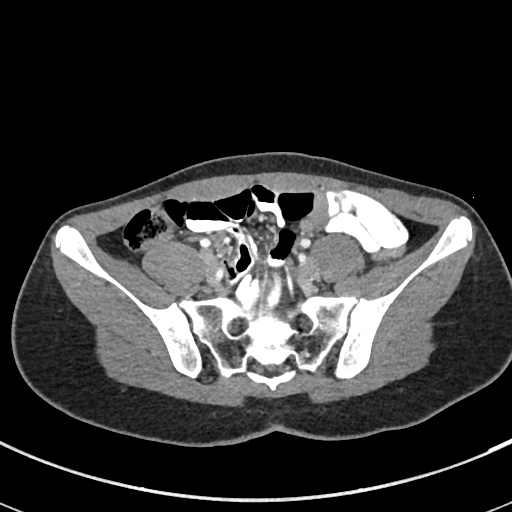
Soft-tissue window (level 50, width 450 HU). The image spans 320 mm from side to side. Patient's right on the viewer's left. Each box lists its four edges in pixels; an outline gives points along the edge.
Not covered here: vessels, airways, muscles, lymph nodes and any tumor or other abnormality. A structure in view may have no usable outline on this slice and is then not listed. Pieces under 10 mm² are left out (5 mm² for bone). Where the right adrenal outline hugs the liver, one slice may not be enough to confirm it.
Axial CT, 16-year-old female, with contrast.
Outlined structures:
[{"structure": "large intestine", "location": ["left=121, top=198, right=187, bottom=254", "outline (404, 244) (406, 246) (404, 253) (396, 259) (388, 262) (377, 262) (371, 259) (370, 255) (375, 251) (396, 248)"]},
{"structure": "small intestine", "location": ["outline (254, 183) (284, 192) (358, 192) (389, 209) (405, 226) (409, 236) (401, 245) (368, 252) (348, 233) (299, 230) (282, 265) (278, 304) (268, 313) (256, 315) (240, 303) (225, 283) (222, 260) (236, 247) (233, 237) (214, 230) (191, 231) (186, 225) (190, 201) (216, 200) with a hole (256, 208) (272, 212) (277, 219) (278, 238) (265, 259) (249, 231) (239, 224)"]},
{"structure": "bones", "location": ["outline (63, 226) (78, 231) (100, 267) (143, 304) (155, 309) (165, 309) (173, 303) (178, 307) (187, 320) (201, 360) (201, 368) (195, 377) (176, 369) (157, 328) (125, 292) (105, 278) (86, 269) (56, 246) (55, 236)", "outline (462, 216) (470, 222) (471, 239) (467, 239) (463, 247) (420, 270) (403, 287) (382, 316) (372, 340) (368, 362) (350, 378) (338, 377) (336, 370) (355, 303) (347, 313) (345, 332) (334, 341) (313, 371) (299, 367) (293, 353) (280, 363) (267, 364) (249, 355) (245, 360) (245, 370) (227, 377) (221, 373) (210, 347) (194, 331) (192, 318) (179, 305) (183, 300) (223, 297) (253, 314) (253, 321) (269, 313) (292, 330) (307, 332) (313, 327) (313, 322) (301, 310) (301, 305) (309, 298) (353, 296) (358, 301) (389, 294) (428, 258) (450, 222) with a hole (238, 315) (249, 320) (249, 327) (245, 332) (231, 336) (226, 326)", "outline (291, 371) (295, 372) (294, 375) (287, 381) (280, 382) (273, 390) (263, 382) (254, 381) (247, 374) (248, 372) (251, 372) (271, 379)"]},
{"structure": "skin surface", "location": ["outline (260, 152) (297, 152) (330, 158) (431, 186) (466, 202) (481, 218) (510, 267) (510, 366) (485, 387) (417, 425) (343, 440) (269, 433) (228, 445) (167, 445) (119, 435) (78, 421) (34, 391) (16, 365) (11, 345) (11, 324) (26, 273) (50, 227) (76, 207) (122, 194) (193, 164)"]}]